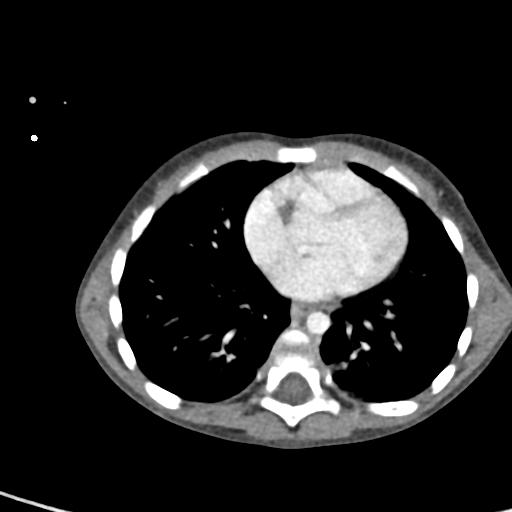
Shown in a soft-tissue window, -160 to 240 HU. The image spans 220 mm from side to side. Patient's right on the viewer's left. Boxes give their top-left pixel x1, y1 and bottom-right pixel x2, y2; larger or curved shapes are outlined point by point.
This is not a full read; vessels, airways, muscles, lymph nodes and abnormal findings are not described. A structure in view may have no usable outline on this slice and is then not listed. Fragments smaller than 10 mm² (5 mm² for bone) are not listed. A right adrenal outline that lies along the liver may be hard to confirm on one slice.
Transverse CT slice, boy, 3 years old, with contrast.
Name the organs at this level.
Spinal canal, right lung, left lung, heart and esophagus.
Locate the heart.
Outline [334, 168, 353, 172, 396, 205, 406, 224, 405, 249, 389, 274, 366, 289, 327, 301, 292, 299, 276, 289, 250, 255, 244, 238, 246, 214, 255, 197, 283, 176]; about 31.1 cm² on this slice.
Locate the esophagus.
At x1=295 y1=304 x2=318 y2=317.
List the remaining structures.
- Spinal canal: x1=278 y1=374 x2=309 y2=404
- Right lung: outline [234, 162, 271, 162, 290, 166, 252, 197, 241, 224, 243, 244, 249, 258, 272, 289, 289, 303, 289, 322, 277, 334, 263, 362, 253, 368, 255, 374, 242, 389, 221, 399, 190, 399, 159, 385, 141, 369, 124, 329, 120, 284, 130, 251, 158, 212, 210, 173] with a hole [234, 326, 238, 331, 228, 349, 237, 358, 221, 367, 218, 359, 207, 362, 209, 352, 218, 347, 221, 336]; about 48.4 cm² on this slice
- Left lung: outline [355, 164, 390, 179, 421, 202, 443, 227, 465, 272, 467, 311, 452, 355, 428, 385, 401, 399, 367, 399, 361, 392, 343, 387, 336, 379, 339, 372, 346, 372, 360, 354, 372, 348, 366, 341, 353, 338, 354, 324, 348, 318, 343, 320, 349, 345, 346, 357, 328, 363, 320, 352, 324, 335, 338, 323, 334, 314, 349, 304, 373, 297, 385, 288, 400, 271, 410, 243, 410, 228, 402, 208, 382, 188, 359, 175, 352, 168] with a hole [383, 297, 389, 297, 395, 303, 392, 310, 397, 317, 393, 321, 378, 315, 385, 310, 381, 303] with a hole [362, 317, 373, 324, 377, 330, 375, 334, 361, 324] with a hole [391, 329, 404, 347, 400, 353, 391, 343, 388, 335]; about 29.7 cm² on this slice
- Skeleton: x1=109 y1=296 x2=121 y2=326; x1=111 y1=250 x2=125 y2=284; x1=118 y1=339 x2=134 y2=368; x1=132 y1=208 x2=153 y2=240; x1=145 y1=383 x2=179 y2=408; x1=180 y1=165 x2=207 y2=185; outline [288, 355, 300, 356, 311, 362, 309, 366, 314, 368, 319, 374, 320, 397, 326, 402, 334, 401, 338, 405, 337, 412, 335, 413, 328, 409, 314, 411, 299, 419, 295, 424, 290, 425, 280, 415, 262, 405, 261, 402, 266, 397, 290, 406, 305, 404, 315, 397, 308, 381, 298, 371, 289, 371, 272, 390, 269, 391, 266, 388, 270, 369, 278, 365, 277, 359, 279, 357, 286, 357]; x1=278 y1=148 x2=315 y2=161; x1=282 y1=330 x2=307 y2=342; x1=370 y1=401 x2=417 y2=415; outline [389, 167, 393, 167, 406, 178, 415, 186, 417, 191, 416, 192, 410, 189, 396, 179, 385, 174, 384, 172]; x1=432 y1=365 x2=454 y2=393; x1=443 y1=218 x2=462 y2=251; x1=458 y1=328 x2=471 y2=354; x1=467 y1=275 x2=478 y2=306
- Outer skin contour: outline [242, 131, 285, 136, 331, 133, 375, 136, 425, 157, 458, 190, 497, 261, 510, 275, 511, 333, 510, 340, 481, 373, 440, 409, 405, 429, 366, 441, 309, 448, 267, 447, 207, 435, 157, 415, 122, 390, 96, 360, 78, 325, 76, 299, 88, 265, 111, 225, 139, 186, 170, 157, 207, 138]